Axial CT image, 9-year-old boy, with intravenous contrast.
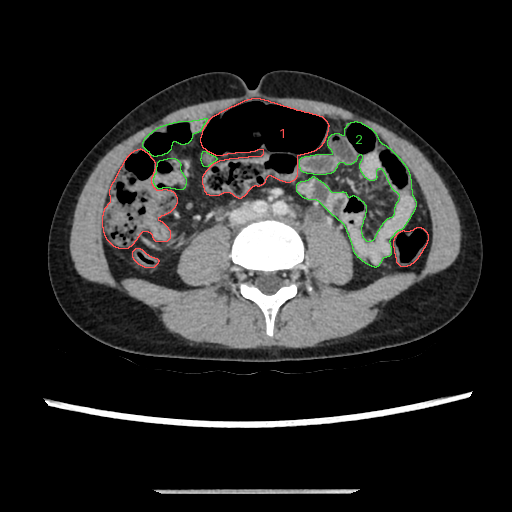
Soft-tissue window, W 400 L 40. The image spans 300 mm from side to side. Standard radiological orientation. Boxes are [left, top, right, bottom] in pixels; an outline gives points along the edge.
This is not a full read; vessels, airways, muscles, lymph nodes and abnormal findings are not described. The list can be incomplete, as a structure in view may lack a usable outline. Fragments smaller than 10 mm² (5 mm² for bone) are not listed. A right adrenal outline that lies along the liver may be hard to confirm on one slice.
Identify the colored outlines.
1: large intestine
2: small intestine
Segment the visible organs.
The large intestine is at outline 140,148 155,162 151,178 153,186 157,190 171,190 177,197 175,207 158,218 170,230 170,238 167,241 155,241 149,232 143,231 131,246 118,248 104,235 102,215 110,201 110,186 120,167 131,152; [132, 248, 159, 267]; outline 251,98 322,116 329,125 325,140 316,150 297,156 297,176 290,182 269,175 263,184 253,186 241,198 229,192 206,194 202,176 213,163 263,153 258,149 215,155 203,148 200,142 202,130 212,116; [393, 227, 428, 266]. Small intestine at outline 203,118 207,119 201,130 194,133 188,143 180,144 174,141 172,143 171,149 167,153 153,156 142,146 144,138 160,126 178,121 191,121; [153, 158, 186, 189]; [200, 151, 217, 166]; outline 354,121 371,128 405,164 416,201 404,227 389,241 391,254 376,267 357,257 339,220 317,200 304,198 296,191 298,182 314,176 332,192 343,191 349,197 358,197 366,205 362,235 367,241 374,238 382,223 393,215 399,197 380,168 376,171 376,179 364,177 359,168 360,154 351,164 340,162 331,173 306,173 299,167 301,157 331,154 328,137 334,133 343,135 346,125. Bones at outline 267,220 280,222 296,232 303,246 303,259 299,263 290,268 266,271 249,269 232,260 232,247 241,231 251,224; outline 243,284 248,287 255,287 265,295 273,295 282,287 288,287 291,285 294,285 296,287 295,295 293,297 288,298 277,309 273,323 272,335 269,335 266,332 266,318 261,308 253,300 246,298 242,295 240,288. Skin surface: outline 282,70 314,74 368,98 417,133 452,169 471,202 482,242 479,279 466,305 443,327 411,343 360,355 304,361 240,362 151,357 121,351 88,335 62,309 52,288 48,269 52,219 60,197 81,161 130,111 177,82 200,74 223,72 253,84 272,72.